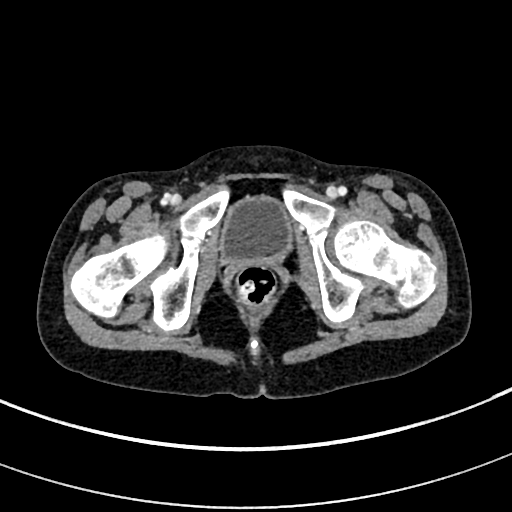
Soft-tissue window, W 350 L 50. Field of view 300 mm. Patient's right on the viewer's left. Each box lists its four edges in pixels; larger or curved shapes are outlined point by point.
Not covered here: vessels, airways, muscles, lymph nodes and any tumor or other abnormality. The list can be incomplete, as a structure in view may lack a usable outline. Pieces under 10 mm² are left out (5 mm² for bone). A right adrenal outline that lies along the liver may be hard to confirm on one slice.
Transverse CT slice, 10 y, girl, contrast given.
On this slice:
| Structure | Location |
|---|---|
| Upper right femur | outline (155, 235) (160, 235) (165, 240) (163, 256) (149, 273) (123, 294) (113, 316) (98, 315) (79, 302) (71, 283) (74, 275) (88, 260) |
| Bladder | outline (255, 195) (271, 196) (283, 205) (292, 229) (290, 246) (282, 255) (270, 260) (247, 263) (224, 261) (219, 250) (224, 218) (234, 203) |
| Rectum | left=234, top=266, right=277, bottom=314 |
| Upper left femur | outline (358, 221) (375, 224) (394, 243) (422, 251) (428, 256) (436, 274) (433, 290) (427, 298) (411, 307) (403, 306) (398, 300) (398, 291) (404, 284) (403, 280) (391, 283) (354, 270) (339, 258) (334, 245) (336, 234) (348, 224) |
| Remaining bones | outline (221, 191) (227, 193) (223, 213) (219, 220) (205, 232) (197, 246) (197, 269) (188, 317) (180, 327) (164, 329) (154, 320) (154, 295) (151, 285) (159, 276) (172, 268) (177, 268) (182, 261) (184, 254) (182, 217) (198, 203); outline (288, 190) (322, 202) (333, 209) (333, 216) (324, 229) (326, 233) (323, 243) (325, 255) (332, 265) (343, 274) (358, 280) (362, 286) (352, 314) (342, 321) (333, 321) (324, 312) (310, 235) (286, 206) (284, 193) |
| Body surface (skin) | outline (248, 144) (290, 148) (335, 164) (391, 168) (426, 184) (453, 219) (469, 272) (471, 320) (461, 342) (410, 373) (298, 401) (186, 397) (125, 389) (93, 381) (62, 366) (42, 344) (36, 323) (36, 302) (44, 262) (54, 235) (80, 195) (110, 176) (138, 170) (167, 171) (219, 148) |